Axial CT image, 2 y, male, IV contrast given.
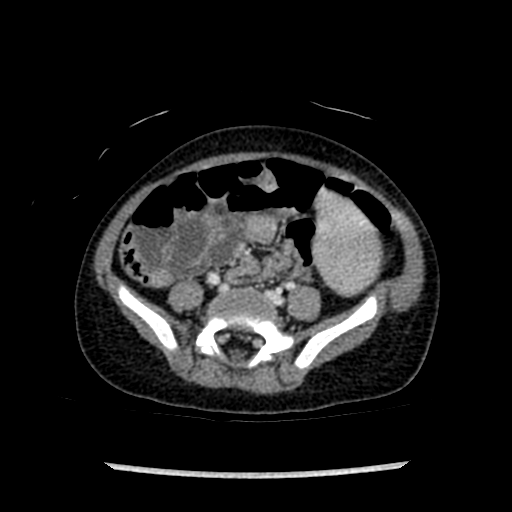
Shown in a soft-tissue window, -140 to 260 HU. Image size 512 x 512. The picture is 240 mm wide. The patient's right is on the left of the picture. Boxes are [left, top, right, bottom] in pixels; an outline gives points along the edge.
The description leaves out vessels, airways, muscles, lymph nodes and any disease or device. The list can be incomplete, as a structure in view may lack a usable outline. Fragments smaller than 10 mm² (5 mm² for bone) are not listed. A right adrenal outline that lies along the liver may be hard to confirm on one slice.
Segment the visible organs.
[{"structure": "spleen", "location": ["outline 323,190 341,196 361,210 373,225 379,240 381,264 378,274 369,285 350,295 339,293 329,286 313,257 317,225 316,196"], "area": "about 11.8 cm² on this slice"},
{"structure": "small intestine", "location": ["outline 264,156 290,158 365,188 391,212 394,218 391,230 382,233 358,205 325,187 316,194 310,210 287,216 279,226 278,234 292,255 289,267 239,282 229,279 224,267 218,266 162,287 155,286 152,273 140,256 137,231 130,220 131,213 145,195 158,184 188,170"], "area": "about 42.5 cm² on this slice"},
{"structure": "large intestine", "location": ["outline 128,226 131,226 135,233 135,244 138,258 151,277 152,282 151,285 148,287 142,285 129,275 124,270 120,262 120,241 122,234", "[283, 215, 314, 283]"], "area": "about 5.6 cm² on this slice"},
{"structure": "skeleton", "location": ["outline 122,287 125,288 140,303 157,314 166,322 171,330 171,333 176,344 173,348 165,346 150,325 140,315 122,301 119,296 119,292", "outline 214,318 222,319 227,324 214,332 213,338 217,347 217,351 212,348 212,353 209,354 201,350 201,348 196,344 196,340 209,322", "outline 262,321 270,322 281,336 290,337 293,341 289,347 277,352 272,352 269,355 269,359 261,359 251,366 251,361 266,342 265,338 260,333 254,330 254,328", "outline 370,297 373,297 376,303 376,310 371,318 334,337 315,355 307,366 301,368 296,364 297,358 308,342 316,334 346,320"]},
{"structure": "outer skin contour", "location": ["outline 253,124 308,130 358,152 392,180 427,229 440,276 437,319 423,363 414,377 398,391 377,399 310,412 277,415 214,413 171,407 129,395 105,381 86,359 76,332 75,289 84,252 103,216 146,172 182,144 221,128"]}]